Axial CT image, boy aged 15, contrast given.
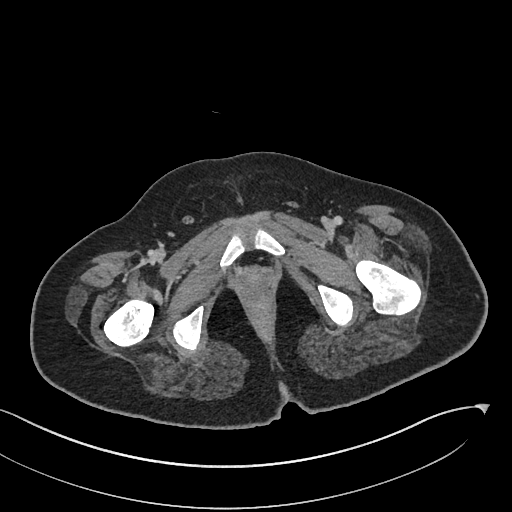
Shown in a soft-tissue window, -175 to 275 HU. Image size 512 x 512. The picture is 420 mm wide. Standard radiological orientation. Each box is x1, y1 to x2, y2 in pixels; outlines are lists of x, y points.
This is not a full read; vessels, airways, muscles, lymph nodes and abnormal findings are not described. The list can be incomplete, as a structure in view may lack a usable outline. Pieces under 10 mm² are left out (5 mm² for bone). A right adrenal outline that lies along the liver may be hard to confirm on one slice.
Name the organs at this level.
Right proximal femur and left proximal femur.
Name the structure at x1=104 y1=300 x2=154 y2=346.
Right proximal femur.
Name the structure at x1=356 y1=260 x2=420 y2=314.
Left proximal femur.
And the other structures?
- Other bones: x1=173 y1=306 x2=203 y2=349; outline [234, 236, 236, 236, 240, 240, 241, 245, 243, 247, 243, 251, 230, 264, 221, 266, 220, 260, 229, 242]; outline [259, 230, 262, 230, 270, 235, 284, 249, 284, 252, 282, 254, 276, 255, 265, 249, 256, 247, 256, 235]; x1=318 y1=285 x2=352 y2=325
- Skin surface: outline [250, 152, 275, 152, 300, 158, 340, 174, 394, 188, 436, 210, 460, 239, 487, 295, 487, 314, 473, 344, 449, 362, 368, 399, 317, 412, 306, 411, 291, 403, 273, 421, 245, 429, 178, 427, 119, 415, 84, 403, 50, 384, 38, 371, 32, 357, 30, 320, 38, 287, 54, 262, 81, 239, 124, 215, 157, 180, 172, 170, 200, 160]